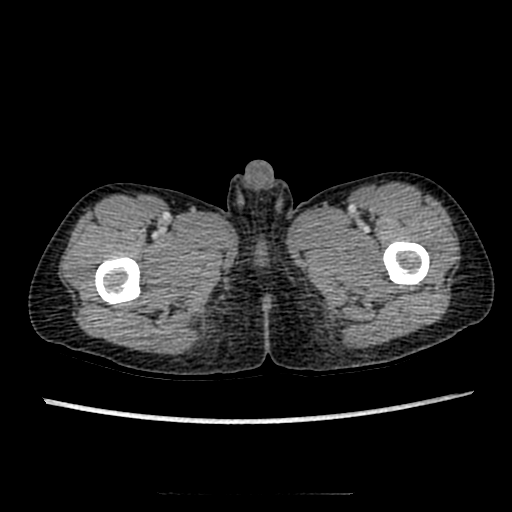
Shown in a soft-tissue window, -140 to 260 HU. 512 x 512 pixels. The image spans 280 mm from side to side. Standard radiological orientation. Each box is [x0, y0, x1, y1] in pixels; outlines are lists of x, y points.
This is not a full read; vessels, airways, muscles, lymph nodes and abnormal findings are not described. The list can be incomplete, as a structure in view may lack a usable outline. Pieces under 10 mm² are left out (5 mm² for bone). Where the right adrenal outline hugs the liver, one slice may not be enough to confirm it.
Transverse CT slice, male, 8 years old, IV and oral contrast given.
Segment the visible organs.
Right proximal femur at [96, 258, 139, 302]. Left proximal femur: [384, 242, 429, 283]. Skin surface: outline 254,162 268,165 299,198 384,172 409,172 432,180 459,204 483,244 494,284 488,312 471,327 418,353 379,365 333,371 302,371 266,364 228,374 150,373 53,344 36,332 28,308 36,266 61,221 83,196 108,184 133,183 176,190 215,203 225,197 233,179.